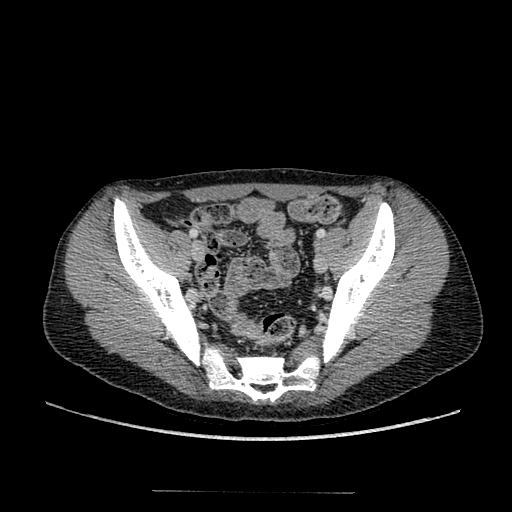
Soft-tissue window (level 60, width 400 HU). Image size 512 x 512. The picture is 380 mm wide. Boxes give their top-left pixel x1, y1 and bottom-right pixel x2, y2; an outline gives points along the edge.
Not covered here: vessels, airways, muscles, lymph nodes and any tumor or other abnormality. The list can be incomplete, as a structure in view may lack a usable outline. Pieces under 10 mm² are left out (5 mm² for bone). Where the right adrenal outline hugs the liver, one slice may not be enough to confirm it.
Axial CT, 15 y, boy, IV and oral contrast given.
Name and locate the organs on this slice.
Small intestine: outline [248, 196, 271, 200, 277, 204, 277, 210, 285, 214, 285, 227, 296, 231, 293, 247, 299, 255, 301, 269, 288, 286, 254, 288, 246, 292, 237, 301, 235, 315, 222, 320, 209, 308, 195, 276, 195, 266, 206, 255, 206, 244, 196, 227, 179, 221, 198, 206, 236, 203]; 51.5 cm². The large intestine is at x1=228 y1=311 x2=297 y2=346; x1=286 y1=195 x2=342 y2=224; 17.3 cm². Bones: outline [116, 199, 125, 204, 139, 242, 152, 263, 165, 272, 170, 272, 178, 281, 198, 336, 198, 365, 180, 348, 151, 303, 143, 299, 146, 296, 121, 262, 113, 218]; outline [207, 349, 217, 350, 227, 371, 237, 380, 240, 380, 243, 375, 238, 358, 282, 358, 282, 370, 293, 372, 304, 360, 315, 357, 318, 360, 316, 375, 313, 379, 315, 387, 313, 390, 289, 389, 273, 401, 268, 397, 254, 400, 246, 393, 235, 389, 212, 388, 209, 384, 211, 380, 207, 371, 208, 364, 203, 361] with a hole [251, 382, 259, 384, 275, 382, 278, 385, 272, 392, 263, 394, 253, 389, 249, 385]; outline [383, 202, 389, 206, 393, 216, 392, 260, 365, 300, 359, 312, 361, 315, 350, 325, 352, 327, 349, 333, 344, 336, 335, 354, 325, 362, 323, 342, 338, 282, 365, 251, 373, 233, 379, 207]. The skin surface is at outline [258, 168, 299, 168, 336, 174, 388, 176, 404, 182, 424, 196, 453, 230, 473, 279, 482, 315, 481, 340, 475, 352, 456, 368, 371, 409, 334, 419, 270, 423, 223, 421, 172, 411, 103, 382, 54, 350, 43, 324, 44, 301, 54, 255, 69, 223, 98, 190, 117, 180].